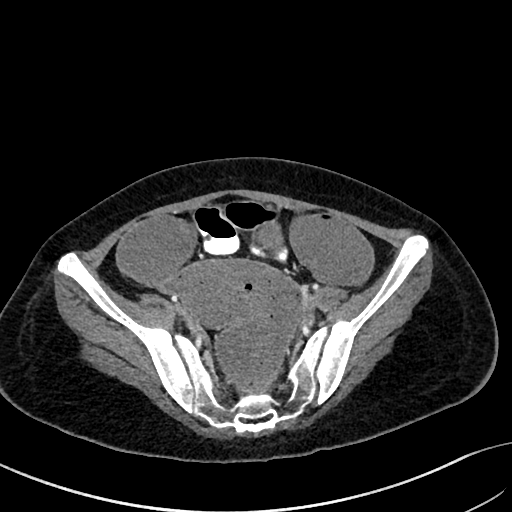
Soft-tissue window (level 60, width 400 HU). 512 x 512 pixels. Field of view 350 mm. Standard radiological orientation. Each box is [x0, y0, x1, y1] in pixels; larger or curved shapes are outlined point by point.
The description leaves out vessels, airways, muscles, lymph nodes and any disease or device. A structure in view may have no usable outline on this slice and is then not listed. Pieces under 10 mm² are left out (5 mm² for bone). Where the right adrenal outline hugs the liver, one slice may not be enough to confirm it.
Axial CT image, 15-year-old girl, with contrast.
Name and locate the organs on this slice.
| Label | Position |
|---|---|
| Large intestine | outline 160,214 184,218 191,223 196,242 187,260 188,265 209,258 253,260 276,268 300,286 303,317 277,377 267,390 244,394 234,388 222,373 216,358 216,330 192,317 177,296 131,280 116,265 116,248 123,234 135,223; [254, 220, 284, 254]; outline 312,212 326,212 342,218 352,224 369,242 374,253 374,266 364,282 352,287 321,283 297,258 289,238 290,222 298,214 |
| Small intestine | outline 231,200 257,201 278,213 276,218 258,225 253,230 252,237 255,244 268,254 276,255 287,246 289,250 286,262 253,253 248,248 251,233 244,229 237,230 240,235 240,243 236,252 212,254 204,250 202,236 195,229 190,212 198,206 222,204 |
| Gonad (ovary) | [192, 321, 210, 345] |
| Bones | outline 70,253 77,257 127,316 144,327 161,328 169,333 191,385 192,410 196,390 175,338 177,335 189,340 197,350 209,376 214,399 235,416 238,412 236,405 250,395 267,395 278,406 290,402 294,391 290,371 308,340 324,327 326,332 311,378 313,396 297,416 281,419 272,428 256,432 238,432 232,425 217,427 193,410 187,411 164,387 146,345 127,326 104,311 75,279 58,269 61,258 with a hole 267,413 274,415 262,423 243,424 237,419 240,416 256,418; outline 419,235 427,241 425,253 397,288 358,329 353,337 344,372 338,385 324,401 318,403 320,383 317,370 332,326 338,321 351,321 365,309 382,287 405,241 412,236 |
| Skin surface | outline 250,156 291,160 343,174 397,198 431,218 447,233 481,283 497,328 495,365 485,384 475,394 456,405 366,441 300,457 243,463 195,463 116,451 38,421 1,397 1,306 39,249 57,230 115,192 155,172 204,160 |